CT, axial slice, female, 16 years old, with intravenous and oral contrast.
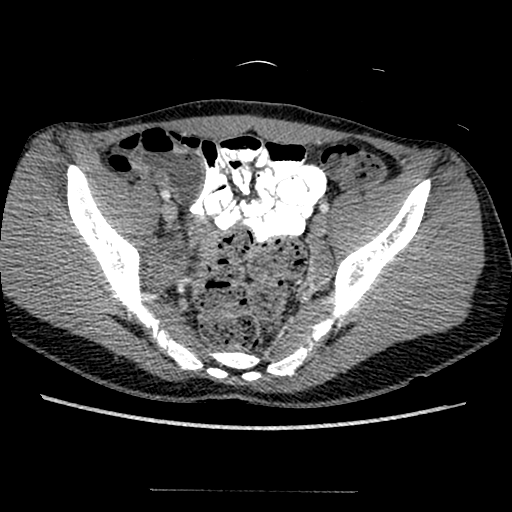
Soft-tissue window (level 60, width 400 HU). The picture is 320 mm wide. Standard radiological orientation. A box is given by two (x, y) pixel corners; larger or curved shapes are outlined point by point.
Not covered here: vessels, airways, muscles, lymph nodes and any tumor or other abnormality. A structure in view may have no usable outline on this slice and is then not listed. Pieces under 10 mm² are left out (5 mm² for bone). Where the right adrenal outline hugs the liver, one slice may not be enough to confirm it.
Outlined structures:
Small intestine at outline (174, 132) (200, 138) (245, 133) (265, 141) (303, 144) (306, 160) (323, 172) (326, 187) (306, 219) (302, 232) (258, 239) (244, 223) (219, 230) (192, 216) (189, 210) (205, 187) (208, 165) (200, 151) (178, 142). Large intestine: outline (154, 127) (166, 128) (176, 143) (198, 153) (205, 161) (206, 176) (203, 187) (198, 198) (189, 205) (182, 205) (176, 200) (164, 171) (157, 170) (147, 179) (131, 181) (106, 163) (108, 150) (120, 138) (138, 130); outline (235, 226) (249, 228) (258, 243) (291, 236) (303, 240) (307, 246) (307, 268) (290, 283) (281, 319) (271, 330) (264, 327) (252, 310) (242, 305) (213, 301) (198, 309) (192, 300) (191, 285) (196, 267) (208, 253) (213, 238); outline (343, 140) (351, 141) (378, 155) (387, 168) (387, 177) (367, 189) (355, 191) (344, 190) (330, 179) (320, 165) (318, 153) (326, 145). Rectum: outline (215, 304) (227, 304) (241, 308) (249, 312) (257, 320) (261, 331) (261, 339) (257, 348) (247, 351) (240, 348) (216, 349) (204, 344) (199, 334) (198, 316) (204, 308). Skeleton at outline (71, 166) (76, 166) (84, 175) (95, 204) (105, 220) (137, 251) (142, 305) (158, 321) (158, 328) (170, 340) (190, 352) (201, 363) (200, 367) (182, 367) (160, 345) (153, 330) (114, 295) (99, 262) (70, 215) (68, 169); (208, 368)-(226, 377); outline (225, 352) (239, 352) (247, 354) (255, 357) (257, 359) (257, 362) (249, 367) (233, 367) (219, 361) (214, 357) (214, 354) (216, 353); (243, 372)-(259, 380); outline (300, 348) (305, 348) (307, 350) (307, 353) (291, 374) (277, 375) (271, 373) (268, 370) (268, 367) (271, 364) (282, 360); outline (327, 319) (331, 319) (333, 321) (329, 329) (318, 339) (314, 339) (312, 336) (314, 326); outline (425, 180) (429, 182) (429, 191) (414, 235) (381, 269) (357, 305) (345, 314) (334, 317) (334, 305) (331, 299) (335, 294) (335, 279) (340, 263) (382, 232) (396, 216) (411, 191). The outer skin contour is at outline (208, 99) (292, 104) (396, 136) (440, 142) (458, 152) (483, 181) (510, 241) (510, 297) (493, 340) (458, 361) (387, 393) (340, 405) (310, 408) (230, 401) (174, 403) (137, 397) (87, 379) (23, 344) (12, 331) (1, 298) (0, 229) (1, 213) (12, 178) (30, 138) (40, 129) (59, 122) (107, 122).